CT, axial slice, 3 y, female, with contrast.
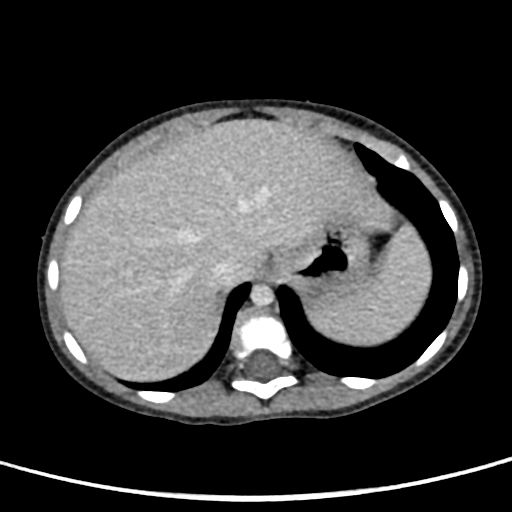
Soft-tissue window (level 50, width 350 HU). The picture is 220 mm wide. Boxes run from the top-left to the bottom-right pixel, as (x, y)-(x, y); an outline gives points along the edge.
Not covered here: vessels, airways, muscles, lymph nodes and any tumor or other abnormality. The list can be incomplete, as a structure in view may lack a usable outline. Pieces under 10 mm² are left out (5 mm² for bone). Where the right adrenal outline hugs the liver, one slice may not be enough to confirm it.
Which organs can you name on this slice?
Liver, right lung, spinal canal, stomach, left lung and spleen.
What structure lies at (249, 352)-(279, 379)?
Spinal canal.
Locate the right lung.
Outline (244, 285) (248, 286) (247, 294) (235, 312) (227, 347) (223, 357) (209, 376) (195, 385) (181, 389) (166, 390) (152, 388) (154, 386) (169, 384) (182, 379) (193, 372) (207, 358) (220, 333) (220, 327) (222, 325) (224, 313) (229, 301); 3.1 cm².
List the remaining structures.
- Liver: outline (242, 119) (278, 122) (326, 142) (388, 208) (393, 227) (388, 230) (371, 229) (345, 213) (327, 213) (303, 243) (269, 249) (253, 270) (219, 290) (210, 342) (194, 363) (159, 379) (132, 380) (116, 376) (87, 351) (64, 308) (62, 267) (70, 232) (90, 200) (124, 170) (189, 136); 87.8 cm²
- Stomach: outline (329, 214) (347, 216) (360, 226) (367, 241) (367, 264) (362, 277) (350, 291) (336, 299) (314, 302) (307, 299) (292, 280) (275, 274) (273, 262) (278, 257) (305, 250); 9.7 cm²
- Left lung: outline (358, 146) (410, 173) (420, 182) (437, 203) (451, 230) (457, 255) (457, 292) (446, 324) (412, 362) (380, 377) (337, 375) (317, 367) (292, 340) (280, 306) (280, 293) (284, 288) (297, 300) (319, 348) (329, 352) (340, 350) (351, 360) (366, 360) (371, 354) (391, 348) (407, 334) (430, 299) (436, 266) (429, 243) (416, 222) (385, 195) (378, 176) (359, 155); 17.8 cm²
- Spleen: outline (406, 223) (421, 240) (430, 264) (425, 297) (408, 324) (394, 336) (372, 345) (345, 343) (317, 329) (308, 317) (307, 308) (334, 302) (355, 289) (390, 239); 14.6 cm²
- Bones: (48, 261)-(58, 288); (64, 333)-(85, 362); (65, 197)-(81, 223); (139, 391)-(173, 402); outline (287, 376) (292, 376) (296, 380) (295, 383) (281, 387) (272, 395) (266, 398) (260, 397) (250, 391) (239, 390) (233, 386) (233, 383) (235, 381) (253, 381) (259, 382) (261, 384) (266, 384) (276, 378); (239, 317)-(290, 357); (342, 377)-(374, 388); (395, 156)-(408, 168); outline (443, 333) (445, 333) (445, 337) (443, 343) (438, 350) (424, 362) (418, 364) (418, 360) (429, 346); (440, 201)-(457, 230); (458, 268)-(467, 298)
- Skin surface: outline (230, 98) (307, 100) (356, 112) (406, 141) (445, 180) (465, 211) (477, 243) (481, 261) (481, 294) (467, 337) (442, 368) (397, 395) (341, 417) (277, 419) (245, 425) (188, 425) (115, 405) (83, 387) (61, 365) (42, 326) (36, 279) (44, 233) (62, 195) (106, 145) (135, 124) (180, 106)